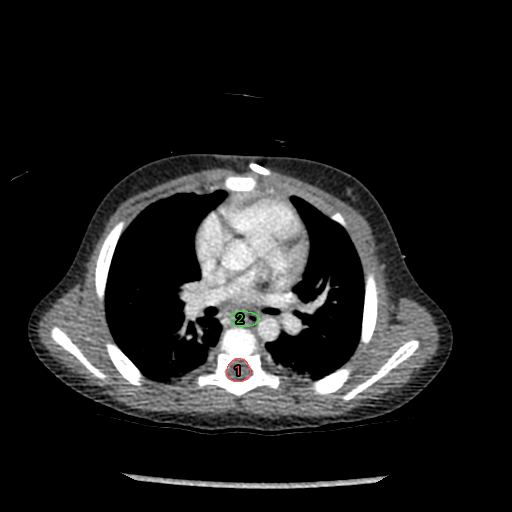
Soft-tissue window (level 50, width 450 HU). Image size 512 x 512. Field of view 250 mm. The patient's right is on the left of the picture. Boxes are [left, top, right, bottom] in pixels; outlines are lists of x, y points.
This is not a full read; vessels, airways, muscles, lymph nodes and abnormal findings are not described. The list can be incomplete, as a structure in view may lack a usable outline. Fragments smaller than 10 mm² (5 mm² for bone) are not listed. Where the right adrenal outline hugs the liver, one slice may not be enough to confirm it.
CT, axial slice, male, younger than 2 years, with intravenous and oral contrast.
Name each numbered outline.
1: spinal canal
2: esophagus
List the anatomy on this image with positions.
| Label | Position |
|---|---|
| Spinal canal | [226, 358, 250, 381] |
| Right lung | outline 218,190 223,191 225,197 200,220 193,234 199,277 181,283 174,290 183,303 183,319 176,332 179,338 186,341 194,339 202,345 204,327 199,320 205,316 206,310 212,308 215,310 213,317 220,326 217,340 205,347 202,360 194,367 158,379 149,377 118,345 106,316 106,288 114,252 132,222 152,204 177,194 203,196 |
| Left lung | outline 294,197 309,202 345,229 363,271 363,312 357,346 344,364 318,379 290,371 277,363 266,348 268,342 282,333 298,334 304,327 298,314 308,313 313,308 294,291 309,252 308,234 292,203 |
| Heart | outline 254,192 272,194 290,203 305,228 307,257 296,283 274,301 253,306 223,303 210,293 204,283 196,251 196,234 201,222 224,202 |
| Esophagus | [230, 311, 258, 326] |
| Bones | outline 54,328 58,328 63,332 87,361 103,374 104,377 101,378 95,375 75,355 59,344 52,337 52,330; outline 120,223 122,223 122,226 111,255 103,292 102,295 99,296 95,284 97,260 106,238 111,231; outline 108,344 115,346 137,369 140,376 138,380 138,385 131,383 117,369 109,355 107,347; outline 234,328 246,330 253,336 255,348 250,354 252,356 258,354 260,368 267,375 277,377 279,383 276,387 259,385 237,395 215,384 201,386 198,383 198,379 201,376 212,375 216,372 218,356 226,352 222,349 224,336 228,330 with a hole 235,357 242,357 253,370 253,375 242,382 229,380 224,373 224,370; [226, 177, 255, 191]; outline 344,369 348,371 347,377 341,386 335,391 326,394 319,393 316,391 315,384 318,381; [334, 215, 344, 223]; outline 412,340 415,340 418,344 409,356 391,368 380,378 358,392 353,397 349,399 344,399 344,396 375,375 404,344; [362, 276, 377, 342] |
| Skin surface | outline 197,153 311,160 349,174 372,194 393,230 411,273 442,310 450,326 449,354 426,387 399,408 359,421 284,431 205,431 158,423 108,408 69,387 43,364 30,342 30,318 39,302 68,269 104,197 118,182 142,166 171,156 |